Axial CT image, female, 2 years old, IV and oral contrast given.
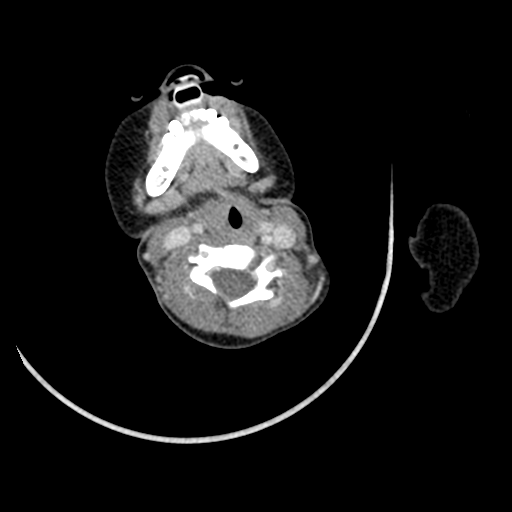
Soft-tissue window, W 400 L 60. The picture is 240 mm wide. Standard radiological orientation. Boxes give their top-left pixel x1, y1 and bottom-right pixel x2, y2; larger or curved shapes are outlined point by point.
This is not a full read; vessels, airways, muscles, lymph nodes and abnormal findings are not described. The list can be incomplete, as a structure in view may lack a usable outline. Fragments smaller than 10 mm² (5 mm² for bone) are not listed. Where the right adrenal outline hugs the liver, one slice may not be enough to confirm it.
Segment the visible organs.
The spinal canal is at x1=212 y1=269 x2=253 y2=298. Bones at outline [174, 119, 183, 120, 184, 123, 182, 124, 182, 127, 185, 130, 188, 130, 191, 127, 190, 133, 193, 135, 193, 143, 186, 149, 180, 166, 165, 191, 159, 195, 152, 196, 148, 193, 146, 188, 146, 177, 158, 156, 158, 152, 161, 150, 161, 140, 169, 131, 167, 125]; outline [211, 107, 217, 112, 216, 116, 218, 118, 223, 115, 227, 118, 229, 126, 252, 150, 258, 162, 258, 167, 255, 171, 249, 172, 242, 169, 236, 165, 229, 156, 206, 139, 203, 133, 203, 127, 208, 123, 206, 120, 197, 119, 193, 116, 188, 119, 184, 117, 189, 116, 202, 108, 206, 110]; outline [201, 244, 222, 248, 232, 244, 246, 245, 252, 249, 253, 256, 247, 265, 242, 269, 219, 266, 218, 268, 214, 267, 205, 271, 203, 275, 210, 278, 211, 283, 215, 288, 215, 291, 213, 292, 192, 281, 189, 276, 190, 272, 198, 264, 189, 261, 188, 258, 190, 256, 195, 257, 200, 254, 204, 254, 199, 248]; outline [269, 256, 272, 257, 266, 264, 266, 268, 268, 268, 270, 271, 280, 270, 282, 273, 280, 276, 274, 276, 264, 287, 264, 289, 270, 291, 273, 294, 273, 296, 266, 300, 255, 300, 245, 304, 233, 306, 231, 303, 234, 300, 245, 295, 257, 286, 257, 268]. Skin surface: outline [193, 92, 213, 93, 240, 102, 258, 112, 272, 127, 289, 157, 297, 201, 309, 222, 328, 275, 326, 294, 311, 314, 291, 328, 247, 347, 209, 345, 191, 337, 172, 322, 152, 290, 133, 243, 119, 225, 106, 190, 106, 156, 122, 121, 146, 101, 152, 106, 159, 100, 167, 104]; outline [439, 204, 452, 205, 464, 212, 475, 231, 479, 252, 477, 267, 468, 286, 455, 303, 441, 310, 432, 308, 426, 302, 422, 273, 409, 246, 420, 219, 430, 208].